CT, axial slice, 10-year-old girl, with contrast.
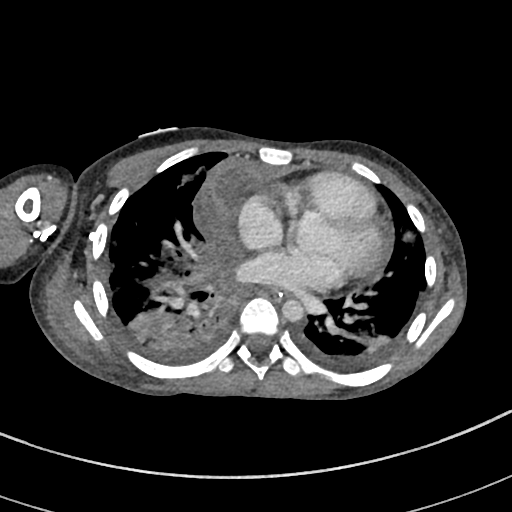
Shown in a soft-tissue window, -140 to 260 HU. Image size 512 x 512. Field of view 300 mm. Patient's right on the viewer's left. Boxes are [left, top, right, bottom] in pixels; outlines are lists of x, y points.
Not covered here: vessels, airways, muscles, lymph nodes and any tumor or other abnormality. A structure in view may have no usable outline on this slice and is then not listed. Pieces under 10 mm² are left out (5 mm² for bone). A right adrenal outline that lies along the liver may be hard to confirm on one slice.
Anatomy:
Right lung: outline 210,152 218,152 222,156 211,166 202,163 193,171 182,172 175,187 181,188 201,177 189,203 193,229 185,229 176,214 171,226 174,238 161,238 157,249 149,251 144,259 127,268 129,271 138,266 144,271 127,276 127,283 138,288 143,295 136,298 139,301 137,310 125,319 123,314 117,313 114,305 114,299 123,287 113,285 110,278 116,266 111,253 118,247 112,230 126,201 175,164
Heart: outline 317,171 357,178 374,189 386,204 393,224 393,243 381,275 357,291 332,298 312,297 280,285 238,280 237,266 256,255 254,249 244,246 236,228 243,205 264,188
Vertebral canal: [247, 333, 270, 355]
Esophagus: [272, 287, 291, 303]
Left lung: outline 311,325 315,327 318,334 324,334 331,338 336,338 337,341 341,344 345,342 352,342 357,346 351,349 345,348 335,353 327,353 323,351 306,334 306,329; outline 398,240 411,248 414,248 418,242 421,243 425,255 423,262 425,285 417,291 413,309 407,320 401,326 396,327 394,333 385,333 377,330 373,321 380,314 376,315 368,311 371,308 370,302 384,293 375,288 377,284 382,279 390,278 394,274 388,265; outline 384,189 388,190 402,204 409,217 409,224 404,221 398,230 394,224 394,216 392,214 392,210 382,191
Bone: [15, 187, 40, 221]; outline 77,300 81,303 94,325 101,334 102,337 100,339 95,339 76,315 74,310 74,303; [92, 224, 107, 258]; [93, 281, 108, 315]; [109, 189, 128, 214]; outline 234,331 239,338 232,349 225,356 231,364 231,368 227,371 222,370 218,364 211,370 205,371 196,376 161,378 150,375 141,370 130,360 128,356 128,353 132,352 157,364 166,366 190,365 210,356 229,339; outline 192,148 194,149 194,151 187,157 177,161 161,171 157,171 157,169 168,158 184,150 189,150; outline 243,345 250,353 247,360 252,365 258,368 262,366 267,366 267,369 264,372 263,377 261,379 258,377 257,373 238,354 238,350; [240, 298, 277, 333]; [260, 148, 291, 164]; [269, 345, 282, 362]; outline 286,331 291,341 301,353 312,363 323,370 339,375 346,375 370,370 384,364 389,364 390,368 379,379 365,385 358,386 339,383 334,381 329,376 316,371 307,373 302,369 298,361 284,347 281,342 281,338; [283, 358, 299, 374]; [353, 163, 379, 182]; outline 421,313 425,315 423,327 419,335 413,341 410,341 407,337 408,330 413,321; [408, 205, 424, 231]; outline 449,300 453,301 453,306 450,312 435,326 425,340 419,346 417,346 416,343 422,334 428,328 438,312; [425, 257, 436, 285]
Body surface (skin): outline 192,126 291,142 362,142 383,150 405,165 446,211 463,247 467,274 465,309 459,325 445,344 419,369 397,383 369,395 348,399 186,393 150,395 94,377 61,355 41,330 25,285 19,282 1,284 1,176 35,164 55,164 78,172 143,134 163,128